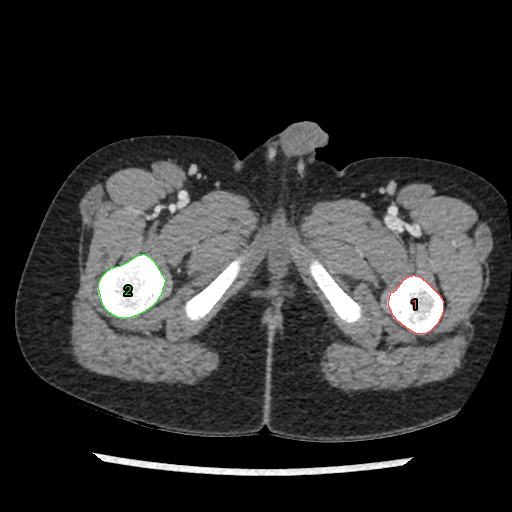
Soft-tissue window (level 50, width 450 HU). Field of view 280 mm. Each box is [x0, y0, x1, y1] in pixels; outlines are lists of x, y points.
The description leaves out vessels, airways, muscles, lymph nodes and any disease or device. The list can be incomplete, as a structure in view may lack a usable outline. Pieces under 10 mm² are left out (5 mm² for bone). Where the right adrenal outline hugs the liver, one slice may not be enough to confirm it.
Axial CT, boy, 9 years old, IV contrast given.
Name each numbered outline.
1: left proximal femur
2: right proximal femur
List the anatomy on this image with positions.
- Right proximal femur: outline 141,254 150,257 157,265 165,279 163,290 157,301 145,311 131,317 117,317 108,312 102,305 98,282 110,268 119,266
- Left proximal femur: outline 412,275 419,276 425,280 443,300 443,312 438,323 426,333 415,333 406,328 395,319 388,306 390,292 395,290 403,279
- Other bones: outline 235,261 238,262 239,267 237,273 220,298 202,317 197,319 191,319 186,312 187,303 204,290 231,263; outline 314,262 317,262 321,265 338,286 359,306 360,316 355,321 348,322 342,319 335,311 311,272 311,266
- Skin surface: outline 300,122 311,123 321,130 323,154 333,164 345,165 384,156 446,162 479,175 503,199 510,213 510,298 487,363 470,394 453,415 415,431 362,441 314,442 270,433 199,436 122,419 60,391 36,374 25,359 16,334 18,286 52,200 69,174 85,158 114,142 150,135 206,138 237,152 247,152